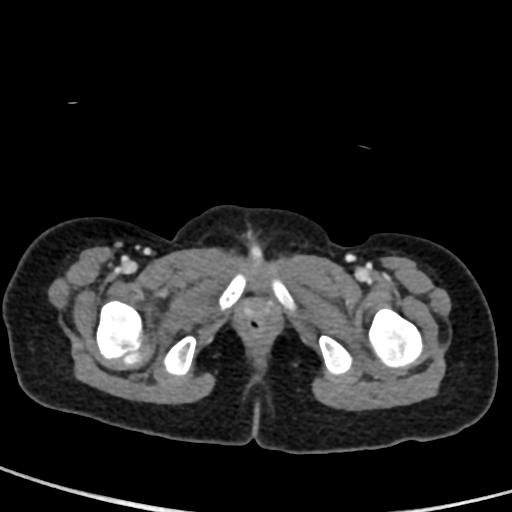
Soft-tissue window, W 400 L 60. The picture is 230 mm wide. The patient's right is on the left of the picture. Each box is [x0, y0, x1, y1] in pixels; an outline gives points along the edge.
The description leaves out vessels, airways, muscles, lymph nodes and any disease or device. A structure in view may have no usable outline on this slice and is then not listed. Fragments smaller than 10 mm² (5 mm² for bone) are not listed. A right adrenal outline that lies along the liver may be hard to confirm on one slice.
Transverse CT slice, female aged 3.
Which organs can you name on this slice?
Upper right femur, rectum and upper left femur.
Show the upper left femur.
At [368, 308, 422, 367].
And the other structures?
- Upper right femur: [96, 300, 142, 365]
- Rectum: [240, 297, 273, 340]
- Remaining bones: [165, 337, 195, 374]; [220, 276, 244, 307]; [274, 283, 291, 305]; [320, 336, 350, 373]
- Body surface (skin): outline 226,205 295,212 318,224 336,240 348,244 377,234 400,233 432,241 453,253 478,283 495,328 497,384 484,414 466,429 442,439 365,451 302,455 256,446 207,445 151,437 50,409 26,394 17,379 1,330 0,296 22,254 36,237 56,224 82,217 114,218 167,234 206,210